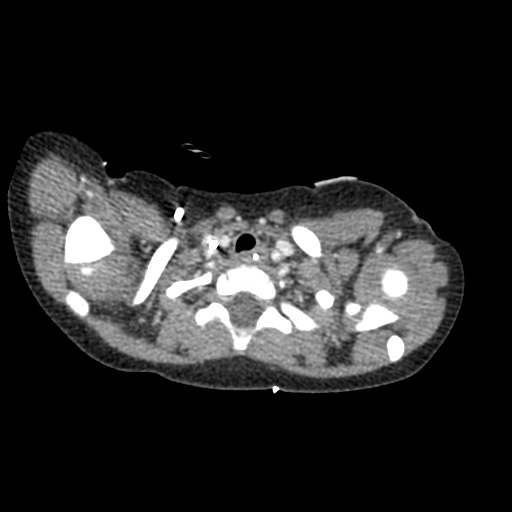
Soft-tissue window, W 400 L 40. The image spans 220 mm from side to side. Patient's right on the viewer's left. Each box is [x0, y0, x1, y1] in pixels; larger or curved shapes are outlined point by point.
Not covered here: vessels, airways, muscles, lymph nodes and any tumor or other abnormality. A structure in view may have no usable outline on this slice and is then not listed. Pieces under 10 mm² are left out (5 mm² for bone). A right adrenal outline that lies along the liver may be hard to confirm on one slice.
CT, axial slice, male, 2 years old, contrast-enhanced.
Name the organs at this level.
Spinal canal and esophagus.
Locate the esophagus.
At [236, 246, 268, 264].
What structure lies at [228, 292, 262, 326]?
Spinal canal.
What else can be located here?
- Bones: [65, 216, 113, 263]; [66, 292, 87, 315]; outline 171,239 175,239 177,242 163,270 146,297 139,303 135,303 134,299 144,280 146,270 153,255 161,245; [166, 272, 211, 298]; outline 213,302 221,304 226,309 228,313 229,322 234,333 238,337 242,331 245,332 246,335 250,336 244,349 237,349 234,347 234,340 230,329 218,317 214,317 203,325 197,323 195,319 197,312 201,309 207,308; [216, 265, 275, 299]; outline 269,307 275,308 282,317 290,322 291,330 288,333 284,333 274,327 265,326 259,329 255,328 260,316; [282, 304, 316, 330]; [292, 226, 320, 256]; [316, 290, 333, 309]; [346, 304, 360, 315]; outline 371,304 377,304 384,307 397,316 397,318 393,321 385,323 375,328 367,330 357,329 356,325 363,319 363,315 366,309; [382, 270, 407, 297]; [387, 335, 404, 360]
- Skin surface: outline 44,132 68,134 88,144 104,160 105,170 113,179 120,179 129,172 148,172 169,180 177,187 183,185 232,192 254,192 291,185 312,188 351,180 380,186 414,210 459,256 464,287 455,321 436,352 416,372 392,383 352,391 296,393 210,389 100,363 77,347 42,309 22,274 12,242 7,213 12,179 26,145